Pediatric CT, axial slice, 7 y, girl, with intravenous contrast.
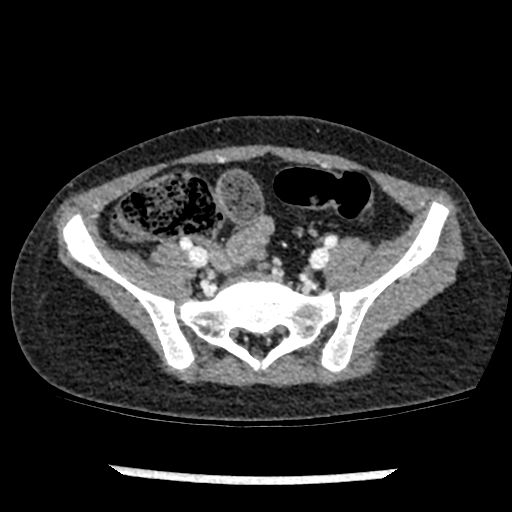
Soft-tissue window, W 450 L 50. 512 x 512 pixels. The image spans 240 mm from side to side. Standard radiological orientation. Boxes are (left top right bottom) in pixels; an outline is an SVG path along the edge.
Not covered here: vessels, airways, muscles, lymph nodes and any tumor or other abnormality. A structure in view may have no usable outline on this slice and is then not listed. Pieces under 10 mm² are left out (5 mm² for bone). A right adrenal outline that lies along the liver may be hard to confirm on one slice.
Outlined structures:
Small intestine at outline M229 168L246 170L256 180L265 202L264 211L273 222V231L264 249V259L226 275L211 264L208 246L213 242L225 246L236 227L215 192L219 176Z; 9.8 cm². Large intestine at outline M172 170L192 172L207 179L225 215L217 235L208 241L177 236L136 243L116 237L111 231L110 219L120 199L140 184Z; outline M290 165L313 166L336 173L344 169L363 172L373 190L372 224L363 227L356 221L345 220L333 207L311 210L279 201L272 192V177L278 169Z; 23.7 cm². Bones at outline M77 214L81 217L102 257L121 276L144 291L173 301L177 324L193 355V360L187 367L178 369L167 362L149 313L131 292L113 279L77 260L70 253L63 236V229Z; outline M242 281L276 282L299 294L332 297L336 314L320 328L310 343L279 356L264 369L259 367L256 370L225 348L199 336L180 317V306L185 302L212 300L223 289Z with a hole M278 324L285 325L290 335L263 359L251 356L228 335L236 326L262 333Z; outline M433 202L448 209L434 250L408 275L404 274L396 278L377 295L364 314L345 367L338 371H331L322 364L321 360L323 349L338 325L341 313L339 301L342 294L358 292L369 287L403 257L419 233Z. Skin surface: outline M240 115H299L342 124L425 160L459 186L479 219L510 255L511 263L510 301L489 358L469 388L434 401L366 413L287 421H212L157 415L82 399L58 389L35 370L25 356L14 329L12 278L28 234L55 195L86 169L136 144L187 126Z.